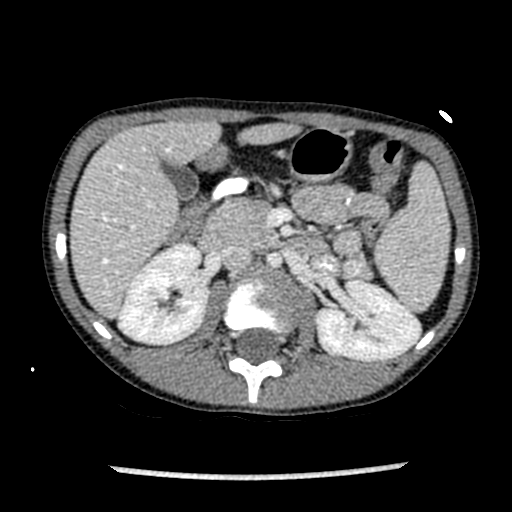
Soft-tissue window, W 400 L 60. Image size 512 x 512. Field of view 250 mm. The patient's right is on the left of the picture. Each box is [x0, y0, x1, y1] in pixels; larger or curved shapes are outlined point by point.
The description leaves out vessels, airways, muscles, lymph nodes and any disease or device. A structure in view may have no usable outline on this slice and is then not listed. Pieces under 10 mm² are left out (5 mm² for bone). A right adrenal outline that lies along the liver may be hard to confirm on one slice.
Axial CT, 6-year-old male, with intravenous and oral contrast.
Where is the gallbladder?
Outline 164,164 174,167 185,167 190,169 195,174 198,185 195,193 191,197 184,201 179,200 178,193 174,184 163,171 162,167.
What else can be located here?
Liver: outline 168,122 211,122 219,126 220,133 208,150 183,166 164,160 160,162 159,169 171,185 177,201 175,224 136,271 121,300 118,316 105,317 86,297 74,269 71,221 78,190 90,161 111,136 138,126; [238, 123, 301, 143]
Right kidney: outline 183,245 194,247 201,259 197,277 207,289 203,318 194,331 174,343 149,344 140,341 122,328 120,311 124,300 136,277 149,262 165,250
Pancreas: outline 233,201 253,202 263,209 268,228 267,236 259,243 239,244 213,251 205,251 200,246 200,237 206,222 218,208
Spinal canal: [234, 327, 277, 361]
Stomach: [291, 128, 349, 176]
Left kidney: outline 345,280 374,284 389,294 418,323 419,337 416,341 396,355 376,361 358,361 325,349 317,335 319,305 340,303 342,300 337,289
Large intestine: outline 377,135 391,135 400,138 405,144 405,160 391,191 389,215 380,230 368,235 360,230 350,213 359,190 362,159 366,147
Spleen: outline 421,161 435,172 439,181 450,222 450,242 437,293 425,309 413,311 385,281 376,262 375,248 388,220 407,204 412,174
Bones: [56, 233, 65, 259]; [93, 322, 111, 338]; outline 246,285 250,285 251,290 254,292 248,298 250,302 248,304 268,314 270,318 273,318 275,327 274,329 258,326 247,327 242,330 238,330 232,329 226,323 225,317 228,312 228,303 231,296 239,286; outline 236,358 241,358 253,366 257,366 268,360 272,360 280,367 281,373 279,375 267,375 261,380 258,387 255,402 251,402 248,398 248,383 245,377 241,373 236,372 230,369 229,367 229,363; [416, 332, 433, 348]; [455, 247, 465, 263]
Skin surface: outline 191,96 310,101 364,108 426,126 452,148 467,178 476,211 479,237 477,283 467,313 453,336 435,358 402,388 368,405 312,415 274,417 197,411 169,403 131,385 103,364 75,333 52,294 42,254 44,204 56,163 77,130 98,114 142,102